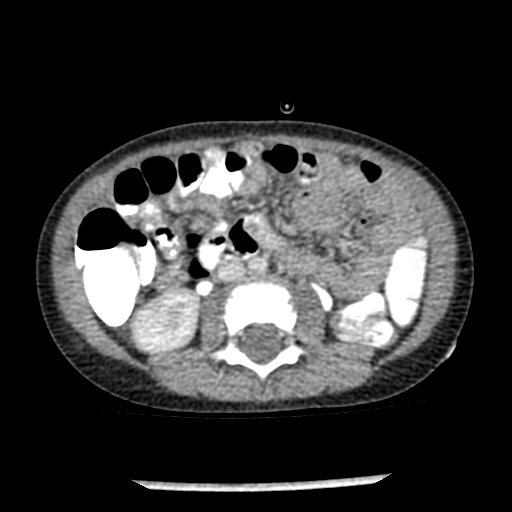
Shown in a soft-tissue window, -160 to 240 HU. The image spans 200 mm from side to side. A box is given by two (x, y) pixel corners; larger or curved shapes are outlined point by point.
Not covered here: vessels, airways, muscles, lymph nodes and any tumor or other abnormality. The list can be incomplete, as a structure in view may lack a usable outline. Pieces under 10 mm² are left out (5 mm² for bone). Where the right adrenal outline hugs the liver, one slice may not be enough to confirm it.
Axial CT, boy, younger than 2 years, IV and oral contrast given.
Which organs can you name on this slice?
Gallbladder, small intestine, large intestine and right kidney.
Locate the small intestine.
Outline (244, 139) (281, 142) (383, 164) (397, 176) (414, 199) (424, 228) (395, 245) (385, 275) (376, 288) (347, 301) (334, 297) (319, 281) (290, 271) (267, 249) (256, 255) (224, 261) (207, 278) (164, 291) (156, 290) (153, 287) (158, 261) (156, 245) (137, 219) (139, 207) (135, 203) (117, 203) (114, 200) (116, 174) (155, 154) (221, 145) (223, 149) (217, 162) (205, 169) (196, 190) (217, 199) (232, 198) (240, 190) (250, 169) (250, 157) (234, 147).
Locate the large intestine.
Outline (114, 204) (137, 207) (135, 219) (155, 246) (156, 269) (151, 285) (139, 293) (130, 317) (117, 327) (108, 327) (98, 317) (84, 291) (76, 265) (74, 233) (78, 219) (86, 210) (92, 206); (198, 149)-(249, 198); outline (422, 232) (429, 241) (427, 270) (419, 308) (408, 326) (383, 348) (368, 347) (335, 337) (330, 321) (337, 309) (377, 289) (386, 277) (395, 248).
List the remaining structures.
- Gallbladder: (92, 177)-(112, 204)
- Right kidney: outline (176, 288) (188, 288) (199, 297) (195, 331) (190, 340) (181, 347) (156, 354) (145, 353) (136, 345) (132, 337) (132, 326) (136, 314) (141, 306) (152, 298)
- Bones: outline (230, 343) (233, 344) (235, 348) (243, 353) (252, 362) (258, 365) (265, 365) (269, 363) (291, 345) (300, 349) (301, 352) (293, 363) (282, 363) (271, 370) (265, 376) (261, 377) (255, 370) (245, 365) (240, 363) (230, 364) (225, 359) (219, 358) (215, 355) (217, 352) (224, 350); outline (260, 282) (278, 285) (289, 294) (290, 297) (287, 302) (291, 305) (291, 310) (296, 315) (291, 331) (282, 329) (272, 322) (252, 322) (231, 335) (223, 317) (226, 313) (225, 306) (227, 301) (232, 296) (231, 293) (238, 286)
- Skin surface: outline (216, 120) (299, 120) (346, 128) (413, 156) (443, 183) (459, 207) (469, 233) (473, 289) (469, 309) (453, 349) (424, 379) (391, 397) (357, 405) (199, 413) (159, 409) (117, 397) (89, 381) (62, 354) (44, 321) (36, 287) (38, 241) (54, 202) (77, 175) (115, 148) (163, 128)